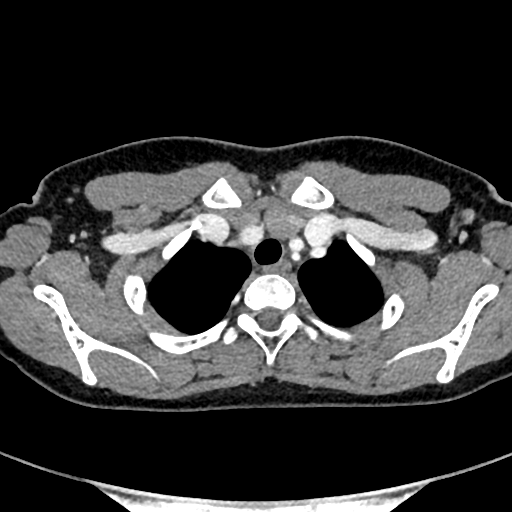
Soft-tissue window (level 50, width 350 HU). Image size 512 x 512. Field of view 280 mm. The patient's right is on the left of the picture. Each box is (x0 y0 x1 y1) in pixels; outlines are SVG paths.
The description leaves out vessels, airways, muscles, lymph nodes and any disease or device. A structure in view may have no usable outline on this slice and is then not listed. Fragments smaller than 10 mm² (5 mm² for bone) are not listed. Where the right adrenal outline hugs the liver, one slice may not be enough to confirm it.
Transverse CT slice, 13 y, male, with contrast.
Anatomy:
Spinal canal at (257 307 281 329). Right lung at outline M192 242L236 250L249 261V272L220 319L196 333L183 331L171 323L150 298V285L154 279Z. Left lung: outline M336 242L346 244L353 251L373 275L381 290V303L378 308L368 317L351 325H335L325 321L312 307L298 279V272L303 264L323 258Z. Esophagus: (262 258 291 273). The bones are at outline M38 285L49 286L61 294L71 318L84 333L95 340L130 353L142 363L115 352L93 349L87 355V363L96 381L93 384L85 382L82 378L80 364L65 336L59 316L48 303L38 299L34 295V288Z; (124 276 145 314); (144 364 155 375); outline M224 321L225 325L215 340L183 353L169 352L157 345L150 337V334L153 332L177 337L194 336L205 332Z; outline M190 227L191 232L184 244L170 257L165 258L162 255L164 248L180 232Z; (203 178 241 208); (224 329 235 343); outline M291 313L294 314L301 323L280 346L271 363H268L265 350L248 332L238 324V317L242 314H246L254 320L260 329L266 332H274L280 328L283 319Z; (245 275 294 310); (291 177 333 209); (306 328 315 338); outline M313 320H317L332 328L344 332L349 337L347 339L337 337L323 330Z; outline M348 234H350L362 246L371 252L374 257L373 264L370 265L367 263L352 248L346 237Z; (382 294 403 328); outline M487 284L497 286L498 291L478 312L470 335L455 363L451 379L441 382L436 377L447 356L446 351L442 347L423 349L394 359L400 352L407 348L432 342L447 335L461 321L473 295Z. Skin surface at outline M345 135L382 138L416 148L478 174L510 199V378L460 399L433 405L290 406L283 409L225 408L165 413L79 405L51 393L1 359L0 213L28 198L59 166L115 146L160 136H201L266 147Z.